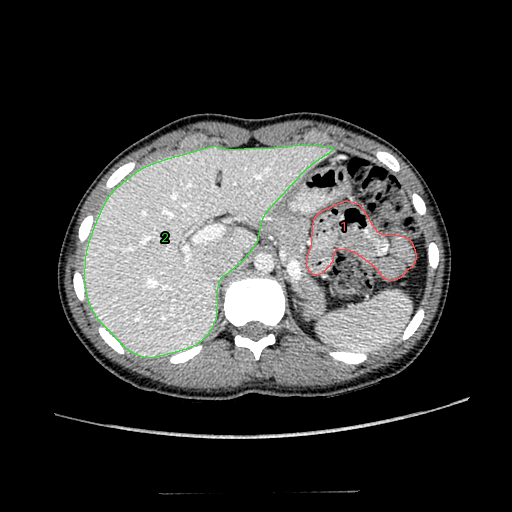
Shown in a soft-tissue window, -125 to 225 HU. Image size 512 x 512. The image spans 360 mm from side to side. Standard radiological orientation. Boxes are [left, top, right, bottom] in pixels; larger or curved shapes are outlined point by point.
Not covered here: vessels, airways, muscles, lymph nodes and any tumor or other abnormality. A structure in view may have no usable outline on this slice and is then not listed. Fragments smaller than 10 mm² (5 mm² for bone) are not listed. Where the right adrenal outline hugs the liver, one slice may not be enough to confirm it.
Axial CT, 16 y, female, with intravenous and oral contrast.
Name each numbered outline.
1: small intestine
2: liver
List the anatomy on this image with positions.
Liver: outline 292,145 321,145 333,149 308,167 272,205 261,221 259,235 251,251 220,279 216,318 208,334 196,345 156,357 137,355 121,345 92,311 84,281 88,242 100,211 113,190 145,166 203,148
Spinal canal: outline 251,321 260,322 264,324 266,327 265,334 258,340 252,340 244,334 245,325
Pancreas: outline 272,210 309,219 303,259 304,266 306,272 323,290 325,297 324,311 313,319 307,320 303,313 305,305 311,300 302,291 300,286 303,279 300,261 297,258 287,262 283,261 278,239 272,234 263,233 262,231
Stomach: outline 334,164 342,165 348,172 352,181 352,188 349,192 308,215 295,215 280,210 279,204 282,198 307,173 322,166
Left adrenal gland: outline 291,289 295,293 301,295 308,300 302,298 296,299 298,313 293,303
Small intestine: outline 343,201 359,204 378,232 404,236 412,242 416,259 413,266 401,277 385,279 370,263 346,249 337,249 332,262 322,273 315,275 308,270 306,258 311,245 314,217 322,210
Spleen: outline 392,287 409,294 412,300 412,312 401,332 387,346 371,351 342,350 326,344 316,334 315,323 324,314 360,304
Large intestine: outline 336,250 355,256 370,266 377,273 375,288 371,293 362,296 346,296 338,293 331,286 326,273 334,262 334,252; outline 350,155 372,160 399,178 417,214 416,235 411,236 401,231 387,231 374,222 356,195 357,184 346,163
Skeleton: outline 76,273 78,273 82,277 84,285 84,296 81,300 77,296 73,286 73,278; outline 90,215 93,218 92,226 87,237 82,241 79,237 79,228 84,219; outline 101,327 105,329 120,344 123,349 123,353 117,352 103,339 98,331; outline 130,162 134,164 133,168 115,185 108,187 106,184 109,177 118,168; outline 195,346 199,346 200,350 193,357 181,363 174,364 171,362 170,360 173,356 180,352 191,349; outline 248,278 274,280 280,285 284,296 284,312 275,325 267,325 258,320 251,320 243,325 236,326 226,317 223,305 226,290 232,282; outline 269,334 273,335 275,341 272,344 267,345 261,351 260,356 257,359 255,358 249,348 239,347 235,344 234,338 237,335 246,337 256,342 263,337 267,337; outline 336,351 362,353 365,356 365,359 357,364 349,364 334,358 331,352; outline 378,152 386,152 392,155 399,164 399,169 397,171 394,171 379,160 376,155; outline 421,309 424,313 424,316 419,325 409,337 404,339 403,334 405,329 414,316; [412, 194, 425, 214]; outline 431,243 435,244 439,254 438,264 435,267 432,267 429,263 428,247
Outer skin contour: outline 294,112 333,116 372,132 395,147 429,188 447,232 451,268 441,315 424,348 397,375 330,397 247,395 229,401 203,403 144,391 113,375 91,355 73,331 58,290 58,261 64,236 87,189 123,150 180,118 194,114 268,118